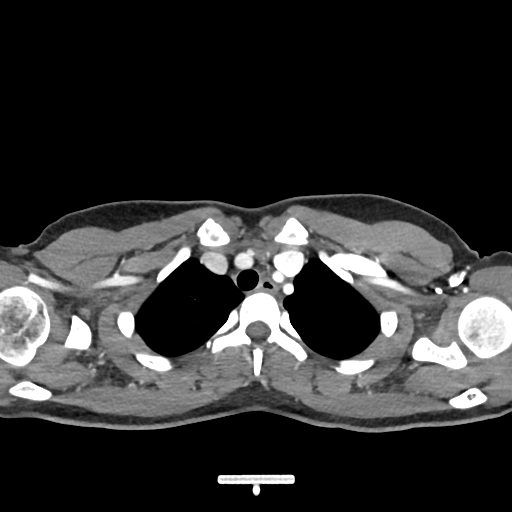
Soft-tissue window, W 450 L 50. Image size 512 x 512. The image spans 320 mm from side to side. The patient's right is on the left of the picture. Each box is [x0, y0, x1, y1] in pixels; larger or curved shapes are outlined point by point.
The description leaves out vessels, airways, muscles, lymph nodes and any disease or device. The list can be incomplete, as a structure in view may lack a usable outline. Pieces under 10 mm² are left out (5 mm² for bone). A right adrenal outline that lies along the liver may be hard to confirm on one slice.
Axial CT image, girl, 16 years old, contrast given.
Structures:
[{"structure": "right lung", "location": ["outline 191,259 212,274 226,276 240,301 200,345 178,355 165,355 153,349 138,332 136,317 158,287 179,266"]},
{"structure": "spinal canal", "location": ["outline 256,321 261,321 269,327 270,333 265,339 256,341 247,334 246,331 248,326"]},
{"structure": "esophagus", "location": ["outline 260,276 264,276 270,279 278,287 278,292 275,296 265,291 253,291 260,281"]},
{"structure": "left lung", "location": ["outline 311,260 324,264 349,285 379,318 376,335 353,355 337,358 315,351 290,321 284,300 294,292 294,279"]},
{"structure": "bones", "location": ["outline 16,286 34,292 45,306 49,319 47,337 36,348 32,358 24,365 9,363 1,358 0,352 1,292", "outline 21,382 31,382 48,391 50,395 46,399 30,399 13,394 10,390", "outline 74,316 79,318 87,325 91,335 89,344 84,349 67,347 65,345 66,339 71,328 72,318", "outline 123,312 129,312 133,317 133,330 129,336 124,335 118,326 118,318 120,314", "outline 138,354 147,354 151,356 162,357 169,363 170,366 168,369 164,371 152,369 138,360", "outline 183,248 186,248 189,251 189,255 187,258 175,267 164,278 159,280 159,273 173,260 179,251", "outline 208,219 213,220 226,233 229,238 226,243 222,245 210,246 204,245 200,241 198,231 200,227", "outline 260,292 271,296 275,300 278,309 287,314 289,322 297,334 294,339 305,353 305,357 302,360 277,343 270,341 268,339 271,330 261,320 252,321 246,326 245,333 249,339 248,343 229,345 216,352 212,350 212,344 220,335 219,330 230,314 234,311 238,312 247,297", "[254, 349, 261, 374]", "outline 289,250 295,250 299,252 303,257 303,261 299,270 293,275 289,275 279,270 274,263 274,258 277,255", "outline 291,218 297,220 307,232 305,243 298,245 290,245 276,240 276,236 282,230 286,222", "[332, 267, 352, 282]", "outline 346,360 371,360 372,363 366,369 357,373 341,373 338,370 338,368 341,363", "outline 384,312 393,312 397,319 395,329 389,336 383,332 381,326 380,319 381,315", "outline 421,338 426,338 440,347 447,347 454,342 465,357 465,365 463,367 455,369 434,361 424,361 415,359 412,355 412,350 416,342", "outline 471,388 476,388 479,390 485,397 484,401 470,407 455,407 451,404 450,401 453,398", "outline 482,297 499,300 510,309 511,315 510,344 490,357 479,357 476,355 462,341 458,333 458,320 464,308 472,301"]},
{"structure": "skin surface", "location": ["outline 352,193 384,196 424,210 444,222 482,254 510,252 510,413 457,425 374,433 313,425 263,411 237,413 160,429 109,429 30,417 1,417 1,246 28,242 71,212 109,202 213,200 240,206 260,206 298,196"]}]